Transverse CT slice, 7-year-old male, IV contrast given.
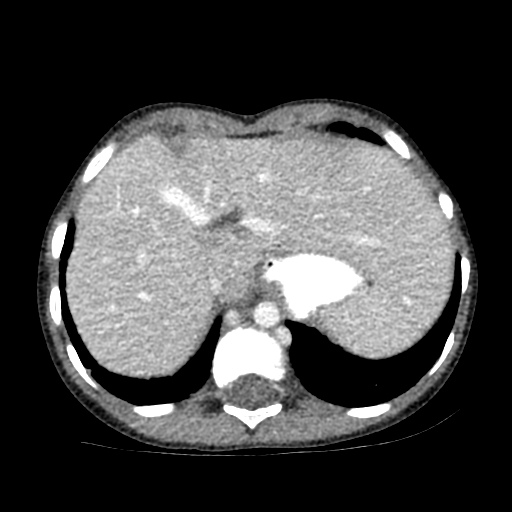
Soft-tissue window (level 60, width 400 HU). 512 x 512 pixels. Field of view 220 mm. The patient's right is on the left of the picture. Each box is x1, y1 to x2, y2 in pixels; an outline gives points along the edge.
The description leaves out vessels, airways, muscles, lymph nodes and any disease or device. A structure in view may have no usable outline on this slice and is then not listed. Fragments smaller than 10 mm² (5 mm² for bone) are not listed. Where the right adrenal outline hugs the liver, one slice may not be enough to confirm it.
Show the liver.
Outline [164, 130, 236, 139, 317, 131, 363, 140, 394, 154, 430, 194, 443, 217, 451, 243, 451, 285, 434, 322, 424, 329, 370, 295, 364, 272, 336, 254, 311, 249, 278, 251, 266, 254, 257, 264, 252, 299, 240, 306, 216, 311, 201, 341, 175, 370, 155, 377, 136, 377, 105, 367, 86, 345, 66, 293, 66, 271, 78, 209, 85, 193, 116, 155, 137, 138]; 115.0 cm².
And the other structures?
- Right lung: x1=61 y1=227 x2=72 y2=272; outline [64, 303, 76, 334, 99, 368, 117, 376, 148, 382, 159, 378, 171, 378, 177, 374, 202, 349, 217, 324, 217, 338, 205, 380, 185, 397, 174, 401, 133, 403, 119, 397, 97, 380, 92, 374, 92, 367, 82, 362, 64, 320, 62, 313]; 7.2 cm²
- Spinal canal: x1=233 y1=375 x2=267 y2=407
- Stomach: outline [297, 253, 323, 253, 350, 264, 365, 278, 364, 291, 342, 305, 319, 309, 306, 322, 294, 320, 277, 297, 262, 294, 257, 279, 266, 258]; 9.7 cm²
- Left lung: outline [457, 273, 459, 300, 443, 347, 431, 366, 407, 389, 372, 405, 348, 406, 323, 399, 303, 384, 290, 359, 293, 337, 288, 322, 313, 328, 345, 354, 360, 360, 393, 358, 415, 346, 439, 322, 450, 301]; x1=334 y1=123 x2=378 y2=141; 15.1 cm²
- Spleen: outline [363, 297, 371, 298, 385, 306, 422, 330, 423, 334, 400, 351, 370, 357, 348, 349, 317, 322, 316, 316, 321, 311, 339, 308]; 7.5 cm²
- Bones: x1=50 y1=288 x2=61 y2=322; x1=52 y1=224 x2=65 y2=256; outline [70, 346, 74, 349, 90, 382, 87, 381, 78, 372, 70, 360, 68, 355, 68, 347]; x1=84 y1=146 x2=112 y2=180; x1=136 y1=404 x2=171 y2=417; outline [236, 328, 250, 328, 264, 332, 278, 343, 281, 350, 283, 370, 279, 378, 271, 379, 251, 372, 239, 375, 223, 386, 217, 384, 213, 373, 216, 349, 221, 339]; outline [273, 404, 278, 404, 280, 406, 278, 412, 274, 415, 262, 419, 253, 426, 248, 425, 234, 415, 228, 413, 225, 409, 226, 406, 229, 405, 247, 410, 256, 410]; x1=350 y1=404 x2=388 y2=417; x1=385 y1=132 x2=408 y2=157; outline [450, 336, 453, 338, 452, 345, 443, 360, 434, 368, 438, 363, 444, 351, 446, 342]; x1=439 y1=195 x2=451 y2=216; x1=462 y1=260 x2=469 y2=287
- Skin surface: outline [316, 98, 359, 104, 393, 120, 416, 143, 460, 207, 473, 249, 475, 289, 467, 332, 449, 374, 424, 404, 397, 423, 363, 437, 320, 447, 196, 451, 157, 447, 123, 435, 96, 417, 70, 391, 54, 364, 41, 324, 37, 296, 40, 256, 48, 224, 65, 188, 99, 139, 123, 117, 145, 106, 181, 102, 247, 113, 290, 101]